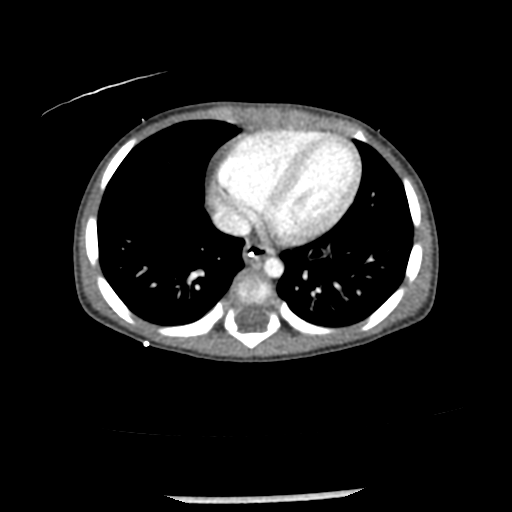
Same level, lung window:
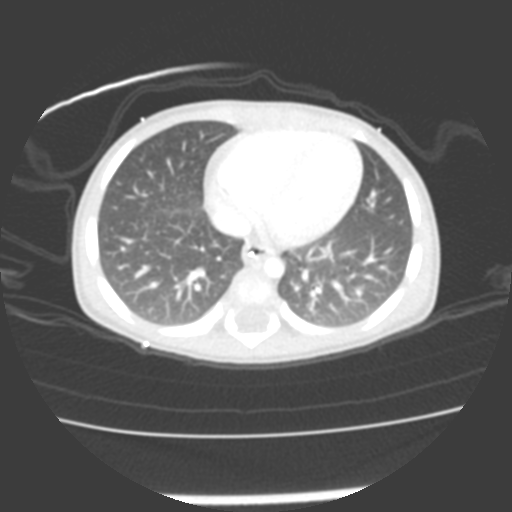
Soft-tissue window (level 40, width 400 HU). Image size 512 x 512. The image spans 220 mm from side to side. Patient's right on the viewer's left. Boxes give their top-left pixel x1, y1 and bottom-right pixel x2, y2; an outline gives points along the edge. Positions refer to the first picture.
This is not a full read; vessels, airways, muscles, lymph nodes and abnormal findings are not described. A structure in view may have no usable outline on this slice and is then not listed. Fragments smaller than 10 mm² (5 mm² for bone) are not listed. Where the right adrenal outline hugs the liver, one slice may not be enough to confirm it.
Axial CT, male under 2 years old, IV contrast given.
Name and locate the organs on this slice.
- Right lung: outline [204, 120, 223, 122, 235, 129, 235, 133, 216, 148, 205, 166, 201, 208, 217, 230, 242, 242, 242, 265, 222, 295, 199, 316, 186, 321, 155, 321, 130, 308, 104, 273, 98, 241, 100, 206, 109, 182, 135, 147, 176, 124] with a hole [199, 267, 205, 271, 204, 276, 198, 279, 201, 288, 198, 291, 186, 288, 178, 295, 175, 286]; 37.3 cm²
- Heart: outline [262, 127, 299, 127, 335, 132, 353, 143, 360, 159, 359, 183, 342, 216, 321, 234, 293, 247, 271, 245, 253, 229, 243, 236, 224, 232, 216, 226, 206, 209, 206, 183, 215, 153, 237, 136]; 27.8 cm²
- Spinal canal: x1=235 y1=304 x2=269 y2=330
- Esophagus: x1=243 y1=241 x2=269 y2=265
- Left lung: outline [358, 143, 374, 149, 403, 187, 412, 225, 411, 248, 404, 274, 391, 294, 357, 321, 342, 325, 309, 321, 295, 313, 278, 293, 278, 282, 285, 270, 282, 254, 324, 235, 353, 203, 362, 178]; 25.2 cm²
- Bones: x1=85 y1=218 x2=97 y2=263; outline [99, 278, 102, 278, 109, 285, 125, 306, 128, 315, 131, 319, 131, 322, 121, 317, 106, 301, 98, 285]; outline [131, 140, 134, 141, 132, 146, 116, 167, 105, 185, 102, 187, 102, 178, 109, 163, 118, 151]; outline [218, 303, 221, 304, 222, 314, 204, 333, 193, 336, 172, 336, 166, 335, 160, 331, 165, 328, 192, 324, 206, 316, 214, 309]; outline [230, 310, 233, 312, 233, 320, 237, 328, 236, 331, 239, 333, 265, 332, 268, 329, 267, 327, 272, 314, 277, 317, 279, 326, 275, 331, 253, 347, 249, 347, 231, 334, 226, 328, 225, 320]; outline [283, 303, 294, 315, 301, 320, 313, 326, 323, 328, 329, 331, 326, 333, 308, 333, 297, 329, 282, 315, 280, 308]; x1=354 y1=132 x2=365 y2=141; outline [400, 289, 403, 292, 395, 307, 375, 325, 370, 328, 363, 329, 363, 327, 369, 321, 370, 317, 393, 294]; x1=404 y1=180 x2=420 y2=225; x1=407 y1=245 x2=421 y2=280
- Skin surface: outline [220, 102, 285, 102, 338, 112, 370, 128, 401, 157, 427, 197, 437, 236, 439, 263, 435, 293, 429, 309, 418, 321, 372, 341, 337, 351, 283, 361, 240, 363, 204, 359, 149, 345, 101, 323, 84, 308, 74, 277, 74, 232, 80, 207, 100, 165, 123, 140, 147, 122, 178, 110]